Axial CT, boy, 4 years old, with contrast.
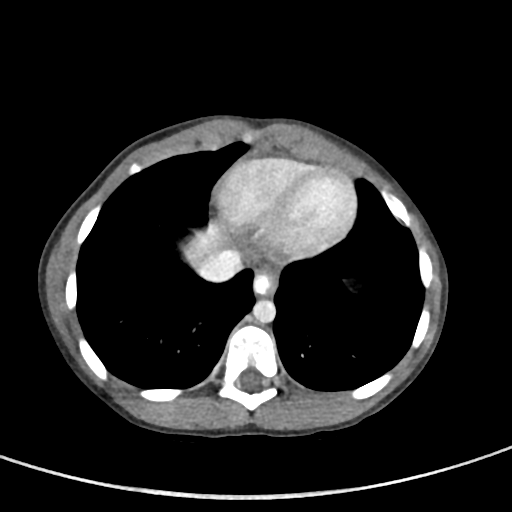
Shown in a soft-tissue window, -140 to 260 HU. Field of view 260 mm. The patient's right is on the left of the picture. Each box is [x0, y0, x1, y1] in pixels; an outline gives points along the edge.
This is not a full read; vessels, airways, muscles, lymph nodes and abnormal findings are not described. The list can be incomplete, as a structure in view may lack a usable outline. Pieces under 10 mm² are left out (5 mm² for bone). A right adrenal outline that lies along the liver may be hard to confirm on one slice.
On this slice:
- Right lung: outline 237,143 244,145 245,150 211,185 205,202 204,220 188,223 170,219 160,221 157,226 160,229 171,225 163,237 163,244 171,257 198,278 219,285 247,271 249,309 231,328 221,354 201,380 187,387 135,385 114,374 104,364 82,328 77,308 76,272 82,245 105,203 132,176 175,156 216,152; 68.5 cm²
- Liver: outline 217,212 223,212 231,217 246,233 248,242 240,248 221,248 210,252 203,260 198,271 187,259 183,251 183,246 197,231 205,232 210,218; 4.9 cm²
- Heart: outline 259,157 284,157 343,173 350,180 356,198 355,214 345,234 329,247 306,258 277,261 265,256 253,238 225,210 228,193 239,168 247,160; 26.7 cm²
- Spinal canal: [239, 367, 262, 391]
- Esophagus: [253, 272, 276, 296]; 1.3 cm²
- Left lung: outline 360,181 377,192 394,220 411,237 423,289 421,308 411,342 392,367 356,387 315,389 293,377 282,361 274,333 278,313 274,298 286,270 313,264 350,236 362,209 with a hole 352,272 376,281 370,295 352,299 341,292 339,278; 49.0 cm²
- Bones: [65, 274, 76, 308]; [77, 207, 99, 243]; outline 81,340 87,343 103,365 105,369 104,379 99,377 91,369 84,359 80,350; [141, 389, 180, 401]; outline 246,326 259,328 270,337 273,343 276,364 276,372 268,377 250,360 234,380 233,385 237,389 250,395 261,393 270,388 275,389 274,396 253,409 248,409 241,403 220,395 225,383 229,341 238,330; outline 385,375 388,375 390,378 386,384 374,394 365,398 356,398 353,396 353,392 355,390; [382, 192, 410, 225]; [413, 310, 429, 346]; [420, 249, 432, 286]
- Skin surface: outline 221,114 298,119 330,130 356,144 402,186 422,213 439,245 447,272 447,305 437,343 420,372 393,400 354,425 296,437 208,438 146,429 119,415 90,391 68,366 50,334 38,295 38,267 44,246 67,209 108,163 136,140 173,124